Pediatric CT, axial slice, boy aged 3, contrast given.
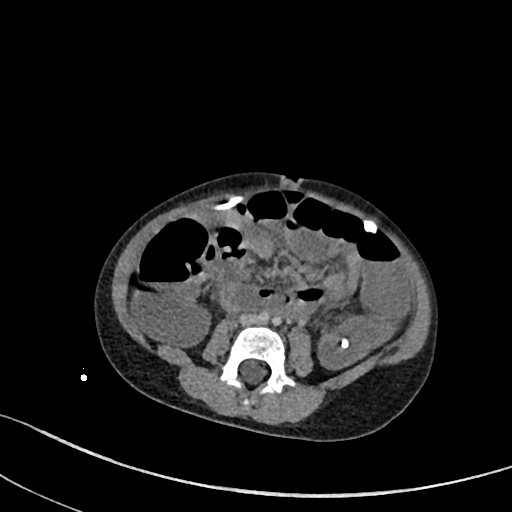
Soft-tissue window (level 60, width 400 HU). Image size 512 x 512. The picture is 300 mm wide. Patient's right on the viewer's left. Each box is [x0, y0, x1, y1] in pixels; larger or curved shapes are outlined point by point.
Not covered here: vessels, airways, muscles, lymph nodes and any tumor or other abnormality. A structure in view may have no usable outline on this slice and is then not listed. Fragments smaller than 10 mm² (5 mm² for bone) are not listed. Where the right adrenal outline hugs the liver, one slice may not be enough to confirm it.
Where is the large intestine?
Outline 181,215 195,218 206,227 217,254 214,261 205,265 206,278 200,284 201,293 197,299 210,313 209,330 199,343 190,347 177,347 149,337 134,323 130,312 131,288 143,245 160,226; [235, 189, 289, 222]; outline 375,228 381,229 401,254 410,288 409,313 390,339 360,360 343,369 326,369 318,359 318,342 336,323 360,312 362,271 355,243 361,235.
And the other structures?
- Small intestine: outline 287,189 303,192 361,218 365,231 354,242 360,268 355,291 346,299 324,305 304,318 228,310 214,304 208,295 207,265 218,259 218,249 207,225 187,213 214,203 212,207 215,210 232,207 239,217 246,216 253,224 281,221 289,214 284,193
- Skeleton: outline 247,328 266,328 279,337 283,345 284,374 292,382 291,384 284,384 279,391 265,391 264,389 272,372 271,367 265,360 255,357 245,358 238,364 236,374 238,385 233,385 222,379 224,367 230,357 232,347 240,333
- Outer skin contour: outline 241,172 272,172 342,186 382,211 423,259 433,281 438,306 433,360 423,385 410,403 376,431 341,441 308,441 266,435 203,419 164,405 135,389 115,370 104,353 96,329 94,297 104,262 119,238 145,213 172,196 209,180